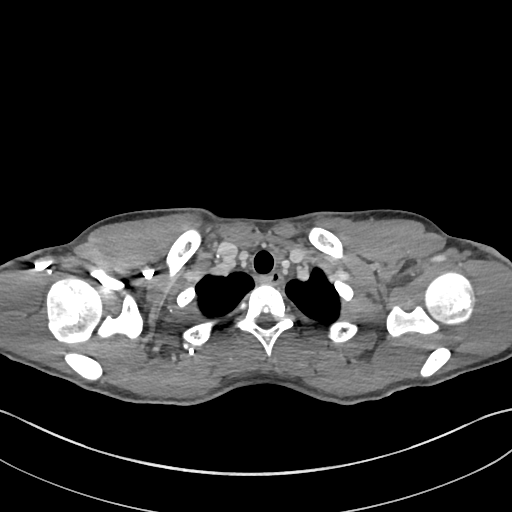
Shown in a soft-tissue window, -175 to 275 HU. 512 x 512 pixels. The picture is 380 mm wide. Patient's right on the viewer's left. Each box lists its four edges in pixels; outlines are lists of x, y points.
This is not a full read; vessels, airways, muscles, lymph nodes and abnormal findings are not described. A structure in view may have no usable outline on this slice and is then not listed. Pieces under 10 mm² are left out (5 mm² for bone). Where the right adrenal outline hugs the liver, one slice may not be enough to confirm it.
Axial CT image, 15 y, male, contrast given.
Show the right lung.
At left=196, top=272, right=253, bottom=316; 9.9 cm².
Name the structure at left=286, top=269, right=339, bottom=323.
Left lung.
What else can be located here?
- Spinal canal: left=258, top=313, right=273, bottom=326
- Esophagus: left=259, top=270, right=283, bottom=285; 1.5 cm²
- Bones: outline (69, 278) (87, 283) (98, 292) (101, 300) (101, 315) (89, 337) (84, 341) (74, 343) (60, 341) (48, 326) (50, 321) (47, 311) (48, 293) (56, 282); left=65, top=353, right=102, bottom=379; outline (126, 295) (130, 296) (137, 306) (137, 309) (142, 320) (141, 331) (134, 338) (131, 338) (126, 334) (119, 332) (115, 332) (106, 337) (102, 337) (98, 333) (99, 328) (108, 316) (113, 319) (121, 313) (122, 305); outline (190, 229) (198, 233) (200, 237) (199, 245) (179, 270) (173, 276) (170, 276) (170, 270) (166, 260) (168, 252) (174, 242) (184, 232); left=177, top=287, right=194, bottom=307; left=184, top=322, right=211, bottom=345; outline (262, 285) (269, 285) (279, 292) (285, 308) (283, 316) (289, 318) (292, 322) (292, 325) (284, 329) (275, 339) (269, 354) (266, 352) (263, 344) (251, 332) (243, 330) (238, 326) (238, 323) (245, 318) (248, 311) (251, 293) with a hole (261, 312) (270, 313) (277, 323) (266, 330) (259, 327) (255, 322); left=309, top=227, right=342, bottom=258; left=330, top=322, right=356, bottom=342; left=334, top=280, right=353, bottom=300; left=386, top=306, right=438, bottom=336; outline (441, 347) (449, 351) (449, 358) (430, 375) (422, 375) (420, 372) (426, 360) (435, 350); left=425, top=273, right=471, bottom=323
- Skin surface: outline (166, 208) (199, 208) (226, 218) (257, 220) (311, 212) (362, 210) (400, 210) (422, 216) (451, 236) (484, 244) (510, 258) (511, 356) (439, 383) (419, 384) (358, 403) (335, 403) (282, 385) (256, 383) (200, 403) (176, 405) (138, 403) (111, 397) (0, 354) (2, 263) (43, 248) (65, 244) (93, 224) (111, 216)